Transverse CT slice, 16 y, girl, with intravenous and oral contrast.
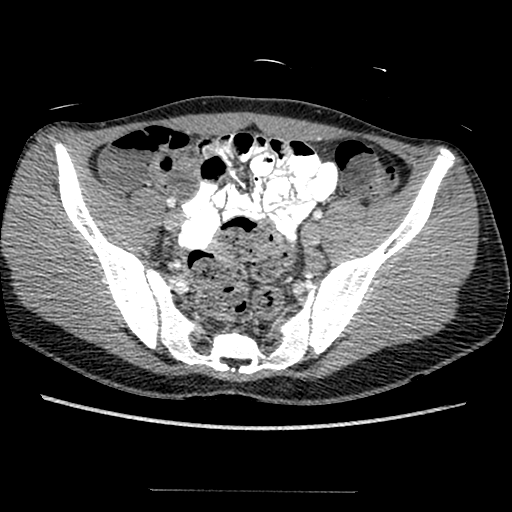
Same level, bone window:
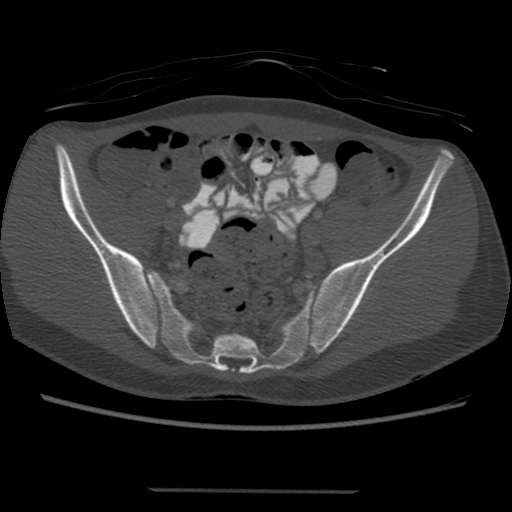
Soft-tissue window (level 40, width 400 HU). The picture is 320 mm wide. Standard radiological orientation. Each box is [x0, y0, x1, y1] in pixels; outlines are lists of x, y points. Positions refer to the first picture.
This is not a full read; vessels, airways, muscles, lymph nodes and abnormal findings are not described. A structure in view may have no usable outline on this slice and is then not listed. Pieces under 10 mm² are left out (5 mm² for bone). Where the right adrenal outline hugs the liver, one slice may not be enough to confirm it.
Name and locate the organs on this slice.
Large bowel: outline 152,124 182,130 190,134 194,141 185,149 158,153 151,161 149,180 144,184 122,195 109,192 102,185 98,175 97,163 101,152 118,136 132,129; [168, 168, 199, 202]; outline 235,216 251,220 269,219 295,248 295,260 274,280 284,298 279,313 271,321 255,317 244,324 235,324 207,317 194,307 196,293 184,273 182,252 185,249 204,249 220,225; outline 345,138 356,138 369,142 391,159 397,171 397,185 391,193 376,201 365,202 345,194 340,189 340,170 334,162 333,149 337,142; area 65.5 cm². The small bowel is at outline 241,130 308,143 322,161 330,162 336,168 335,189 299,223 295,241 285,236 270,218 254,218 239,213 222,220 204,246 180,245 178,235 184,222 181,206 200,189 200,174 194,165 181,163 162,183 156,183 152,171 154,162 166,153 187,150 198,137; area 50.7 cm². The bone is at outline 58,144 65,148 71,159 87,211 101,234 111,244 135,256 146,271 156,272 169,287 174,307 190,322 201,324 188,334 194,350 200,354 211,349 215,338 222,334 246,336 268,351 277,348 284,336 272,328 280,328 300,313 310,299 313,306 316,304 324,292 326,277 334,268 369,254 397,229 441,150 449,151 453,161 437,188 427,220 376,270 357,310 338,336 318,353 308,345 297,361 282,369 266,367 242,373 239,369 251,363 248,357 222,356 219,360 227,369 221,371 175,357 159,330 153,347 133,332 114,301 97,254 62,204 56,156. Body surface (skin) at outline 200,96 284,98 310,102 397,134 440,140 457,148 483,185 510,263 510,298 496,335 470,353 400,386 358,399 322,405 285,405 232,395 200,399 138,395 86,377 18,339 1,297 1,213 16,167 30,138 44,126 60,120 111,120.